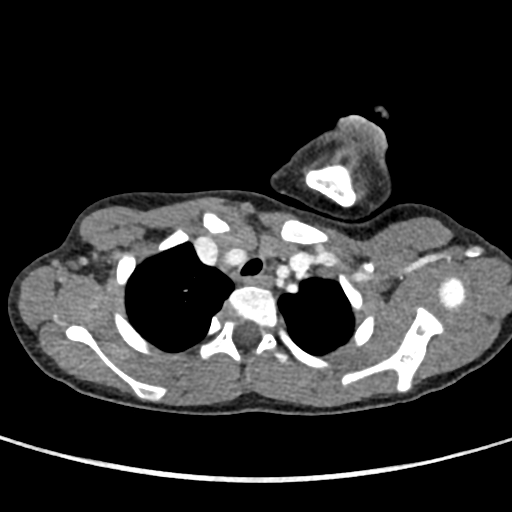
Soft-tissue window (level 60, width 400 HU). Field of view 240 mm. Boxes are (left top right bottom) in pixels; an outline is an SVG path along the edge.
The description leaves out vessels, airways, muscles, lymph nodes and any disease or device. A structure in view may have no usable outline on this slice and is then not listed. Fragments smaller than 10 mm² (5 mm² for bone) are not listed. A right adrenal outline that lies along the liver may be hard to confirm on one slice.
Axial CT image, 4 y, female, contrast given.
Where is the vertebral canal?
At (236 324 259 346).
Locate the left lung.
Outline M307 280L334 282L347 299L353 320L349 336L342 343L322 353H311L292 338L286 318L278 304L284 295L297 294L300 285Z.
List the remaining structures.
- Right lung: outline M183 244L190 245L204 266L220 272L233 286L209 319L207 330L200 339L184 349L167 351L145 337L132 322L126 306V290L139 266Z
- Esophagus: (242 275 273 287)
- Bone: outline M73 325L81 326L84 328L92 337L100 351L120 371L137 382L163 388L165 390L164 393L157 399L139 396L134 389L107 365L89 345L81 341L72 340L66 335V330Z; outline M116 314L120 315L144 341L147 350L146 353L132 347L123 338L116 325Z; (117 256 135 284); (159 230 188 249); outline M227 322H231L233 324L231 340L239 355V359L237 360L225 352H216L207 357H202L200 352L202 346L212 342L220 334L224 325Z; (203 213 229 233); (209 317 220 333); (230 287 276 326); (257 334 275 353); outline M281 332H283L302 351L323 361L326 365L321 367H314L301 361L295 356L284 342L280 333Z; (281 220 327 243); (306 166 355 206); (340 275 361 308); outline M420 307L430 313L441 324L442 331L433 334L429 338L424 356L413 373L407 389H398L399 376L398 372L393 368L373 372L346 384L342 382L345 375L365 370L391 357L399 349L405 335L416 318L417 309Z; (355 316 373 345); (440 278 463 307)
- Body surface (skin): outline M353 116H368L381 125L391 185L398 198L435 208L510 253V345L485 364L455 383L413 402L345 415H170L132 411L83 395L46 374L28 355L8 315L7 300L11 286L28 264L61 241L89 206L127 192L260 190L300 147Z